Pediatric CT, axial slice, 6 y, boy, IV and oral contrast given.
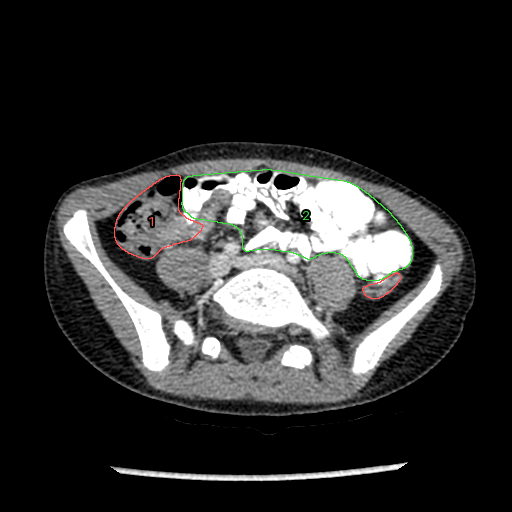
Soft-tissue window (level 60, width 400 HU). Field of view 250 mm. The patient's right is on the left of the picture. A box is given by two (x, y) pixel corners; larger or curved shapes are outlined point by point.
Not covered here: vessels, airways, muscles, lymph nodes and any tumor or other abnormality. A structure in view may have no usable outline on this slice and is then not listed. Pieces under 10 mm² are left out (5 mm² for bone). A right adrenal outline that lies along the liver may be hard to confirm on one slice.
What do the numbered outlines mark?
1: large intestine
2: small intestine
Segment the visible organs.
The large intestine is at outline (176, 174) (181, 179) (178, 209) (187, 218) (202, 224) (201, 230) (190, 240) (162, 248) (151, 258) (128, 253) (117, 244) (114, 237) (114, 227) (119, 213) (153, 183) (165, 176); outline (396, 272) (399, 273) (400, 279) (389, 292) (379, 298) (370, 298) (364, 294) (362, 290) (364, 286) (379, 282). Small intestine at outline (262, 169) (344, 180) (358, 186) (401, 225) (412, 246) (410, 263) (382, 279) (366, 280) (359, 277) (339, 253) (322, 253) (307, 259) (274, 249) (245, 251) (241, 233) (235, 226) (193, 218) (183, 210) (182, 183) (187, 176). Bones at outline (79, 210) (86, 213) (92, 243) (99, 260) (111, 278) (134, 301) (160, 315) (161, 329) (169, 346) (168, 363) (160, 370) (152, 370) (144, 365) (138, 333) (122, 301) (97, 268) (66, 237) (64, 226); (174, 320)-(193, 343); (202, 337)-(220, 357); outline (259, 267) (274, 270) (288, 279) (312, 315) (327, 330) (324, 336) (317, 337) (308, 327) (295, 322) (272, 327) (236, 318) (227, 313) (213, 298) (214, 294) (230, 280) (239, 278) (246, 270); (282, 345)-(311, 368); outline (436, 266) (439, 266) (441, 272) (440, 289) (437, 293) (400, 328) (388, 342) (372, 368) (365, 372) (355, 372) (353, 366) (356, 350) (359, 345) (367, 336) (405, 308) (421, 292) (430, 280). Skin surface at outline (223, 141) (292, 144) (337, 154) (407, 186) (456, 222) (473, 256) (475, 291) (459, 337) (431, 370) (394, 393) (356, 407) (295, 416) (246, 417) (197, 411) (136, 393) (101, 373) (73, 347) (52, 313) (44, 280) (46, 230) (58, 200) (68, 189) (90, 178) (117, 172) (189, 146).